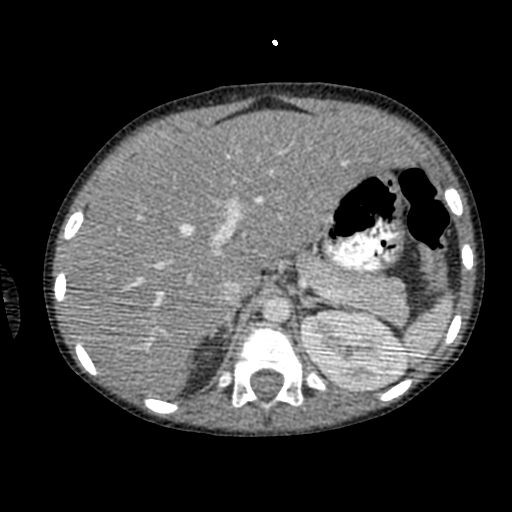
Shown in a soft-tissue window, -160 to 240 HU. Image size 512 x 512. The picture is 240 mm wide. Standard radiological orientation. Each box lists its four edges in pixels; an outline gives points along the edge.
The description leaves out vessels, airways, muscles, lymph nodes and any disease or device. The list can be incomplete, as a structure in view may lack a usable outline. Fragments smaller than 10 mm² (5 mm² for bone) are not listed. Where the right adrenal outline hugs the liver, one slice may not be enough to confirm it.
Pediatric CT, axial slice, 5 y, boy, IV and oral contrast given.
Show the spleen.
Outline (444, 294) (449, 296) (449, 303) (451, 306) (451, 313) (445, 330) (432, 351) (421, 362) (413, 366) (410, 364) (403, 340) (404, 331) (411, 323) (440, 300).
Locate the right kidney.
At left=202, top=350, right=210, bottom=361.
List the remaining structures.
Spinal canal: left=250, top=369, right=283, bottom=398
Liver: outline (272, 110) (314, 112) (354, 122) (404, 143) (416, 159) (403, 167) (368, 171) (349, 182) (334, 199) (312, 241) (270, 263) (197, 344) (187, 380) (174, 396) (155, 397) (128, 388) (88, 354) (74, 331) (68, 310) (68, 260) (92, 204) (112, 177) (150, 146) (216, 120)
Stomach: outline (370, 173) (383, 174) (393, 182) (401, 196) (405, 222) (405, 246) (400, 259) (374, 273) (342, 267) (329, 261) (322, 253) (322, 238) (336, 202) (353, 184)
Pancreas: outline (304, 254) (349, 274) (385, 276) (396, 280) (407, 296) (408, 314) (405, 322) (399, 326) (394, 325) (374, 313) (342, 305) (311, 291) (298, 277) (297, 262)
Large intestine: outline (412, 165) (420, 165) (427, 170) (449, 212) (450, 229) (446, 246) (448, 286) (443, 292) (434, 290) (427, 283) (420, 255) (408, 233) (407, 209) (397, 177) (403, 168)
Right adrenal gland: left=210, top=310, right=233, bottom=344
Left kidney: outline (319, 311) (362, 312) (386, 325) (403, 347) (406, 365) (402, 373) (370, 391) (356, 391) (332, 383) (307, 356) (301, 340) (303, 320)
Skeleton: left=54, top=274, right=65, bottom=300; left=64, top=212, right=83, bottom=238; left=76, top=344, right=96, bottom=374; left=146, top=399, right=176, bottom=413; left=218, top=374, right=231, bottom=387; outline (266, 328) (281, 333) (287, 339) (301, 365) (299, 386) (301, 402) (295, 405) (276, 399) (284, 384) (284, 375) (271, 367) (261, 367) (249, 376) (250, 387) (255, 398) (236, 406) (232, 402) (236, 384) (234, 374) (236, 365) (245, 359) (241, 355) (244, 344) (255, 330); left=307, top=373, right=324, bottom=389; left=381, top=380, right=410, bottom=400; left=445, top=189, right=462, bottom=215; left=446, top=316, right=460, bottom=343; left=462, top=245, right=472, bottom=268
Outer skin contour: left=0, top=278, right=11, bottom=299; outline (260, 82) (326, 82) (371, 90) (406, 106) (440, 136) (469, 184) (480, 219) (485, 275) (479, 313) (461, 354) (440, 377) (403, 405) (367, 421) (315, 433) (265, 437) (212, 435) (158, 425) (104, 397) (70, 367) (60, 352) (43, 296) (44, 256) (50, 230) (78, 175) (98, 150) (130, 121) (177, 98) (220, 86)